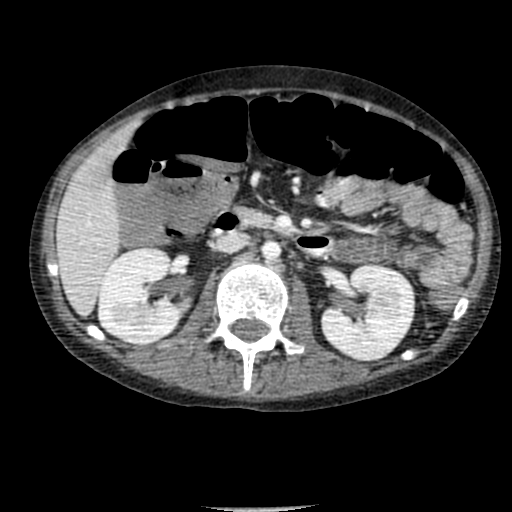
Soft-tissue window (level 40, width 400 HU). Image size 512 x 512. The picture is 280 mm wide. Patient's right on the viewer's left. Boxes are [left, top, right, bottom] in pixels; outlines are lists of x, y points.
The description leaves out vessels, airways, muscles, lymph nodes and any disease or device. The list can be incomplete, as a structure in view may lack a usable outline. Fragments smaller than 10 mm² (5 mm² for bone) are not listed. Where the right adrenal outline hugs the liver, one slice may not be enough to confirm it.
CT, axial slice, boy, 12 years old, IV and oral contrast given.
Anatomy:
- Liver: outline 138,117 141,120 127,145 111,164 119,250 101,278 92,312 84,317 66,297 60,279 55,243 59,207 72,175 88,153 119,126
- Right kidney: outline 150,247 168,250 175,264 170,273 151,284 148,290 150,298 158,301 188,295 190,303 168,334 148,343 133,343 112,335 100,325 100,287 107,271 119,256
- Large bowel: outline 262,90 297,90 340,98 386,112 424,130 439,141 457,162 465,180 470,209 438,195 418,178 405,180 393,173 381,177 367,176 335,168 319,173 276,157 259,156 243,166 235,196 198,235 174,243 124,249 113,168 146,118 160,110 221,94; [430, 285, 460, 312]
- Duodenum: [211, 209, 240, 235]; [295, 234, 332, 254]
- Vertebral canal: [233, 319, 265, 342]
- Small bowel: outline 390,173 400,182 415,182 447,201 469,224 472,230 472,263 463,281 427,287 412,272 395,262 393,254 400,246 438,247 440,242 434,234 407,224 394,210 377,207 349,218 313,203 314,191 323,180 341,176 385,180
- Left kidney: outline 364,265 385,266 401,272 408,280 414,298 412,320 404,337 385,356 371,361 352,358 338,349 325,336 322,324 322,315 330,307 356,318 363,313 362,303 349,278 355,268
- Bone: [48, 264, 57, 275]; [88, 325, 103, 339]; outline 241,262 268,268 277,274 287,295 286,307 278,326 279,332 295,346 303,347 301,353 288,353 285,344 277,338 271,349 258,351 254,356 248,389 244,387 244,362 241,353 227,347 221,335 214,335 221,322 217,303 218,286 228,272 243,264 with a hole 252,309 257,317 271,326 271,330 256,342 246,343 230,333 227,325 239,317 245,317; [402, 351, 412, 359]; [454, 298, 467, 319]
- Body surface (skin): outline 254,65 322,68 384,86 413,102 443,125 481,170 499,220 501,257 497,286 487,316 473,340 454,362 436,375 380,396 309,411 272,412 177,405 134,391 98,373 72,355 50,329 31,283 29,244 36,206 59,162 96,127 154,90 195,74